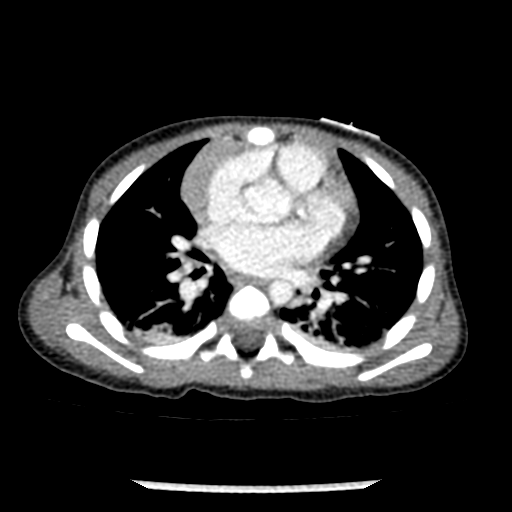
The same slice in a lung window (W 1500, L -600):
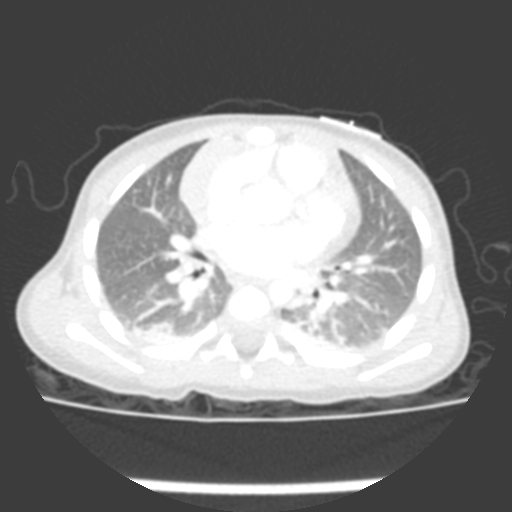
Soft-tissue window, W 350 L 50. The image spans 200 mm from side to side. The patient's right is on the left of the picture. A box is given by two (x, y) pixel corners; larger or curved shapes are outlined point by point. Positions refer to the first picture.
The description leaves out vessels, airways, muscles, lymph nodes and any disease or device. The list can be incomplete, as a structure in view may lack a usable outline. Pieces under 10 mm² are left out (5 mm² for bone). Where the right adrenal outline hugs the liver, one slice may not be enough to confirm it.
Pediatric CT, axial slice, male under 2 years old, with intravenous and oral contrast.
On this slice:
Spinal canal: (236, 327)-(259, 351). Right lung at outline (195, 140) (204, 143) (184, 175) (182, 196) (197, 228) (195, 235) (181, 244) (181, 265) (177, 272) (180, 293) (187, 303) (192, 302) (216, 268) (226, 276) (231, 293) (222, 313) (194, 332) (177, 333) (163, 327) (128, 327) (109, 307) (96, 272) (95, 248) (100, 224) (109, 209) (141, 174) (170, 151). Left lung: outline (347, 159) (364, 165) (392, 192) (407, 211) (421, 248) (421, 270) (408, 306) (389, 326) (366, 332) (350, 331) (340, 315) (345, 304) (360, 298) (347, 286) (347, 275) (365, 272) (372, 261) (367, 254) (350, 259) (342, 254) (361, 221) (359, 199) (344, 166). Heart: outline (279, 144) (302, 144) (324, 152) (347, 181) (351, 208) (340, 235) (309, 264) (278, 274) (249, 271) (230, 263) (214, 245) (208, 221) (210, 182) (218, 167) (229, 158) (254, 148). Thymus at outline (215, 140) (235, 142) (240, 145) (240, 148) (235, 153) (220, 161) (210, 173) (206, 186) (205, 220) (203, 223) (200, 223) (196, 220) (186, 204) (181, 187) (184, 176) (193, 160) (206, 145); outline (307, 138) (323, 140) (332, 144) (336, 153) (337, 161) (327, 150) (310, 143) (306, 139). Esophagus: (228, 271)-(265, 285). The bones are at outline (71, 323) (76, 323) (81, 326) (95, 339) (114, 353) (138, 365) (142, 369) (142, 371) (136, 372) (110, 357) (92, 344) (82, 340) (76, 340) (70, 337) (66, 331) (66, 327); (83, 219)-(98, 257); (83, 266)-(99, 304); (100, 312)-(127, 343); outline (142, 165) (143, 169) (136, 178) (114, 201) (111, 201) (112, 194) (119, 183) (128, 174); outline (212, 322) (215, 324) (216, 327) (215, 333) (211, 337) (202, 342) (187, 358) (157, 358) (143, 351) (144, 349) (149, 347) (174, 344) (191, 338) (204, 330); (201, 334)-(236, 361); outline (246, 286) (251, 286) (262, 293) (266, 298) (269, 307) (263, 314) (259, 316) (254, 316) (250, 319) (241, 319) (233, 315) (230, 311) (230, 302) (232, 298); (248, 127)-(273, 145); (257, 334)-(293, 363); outline (284, 324) (286, 324) (293, 332) (304, 340) (319, 348) (327, 351) (354, 354) (362, 359) (353, 365) (345, 367) (328, 367) (309, 363) (304, 359) (297, 348) (282, 334) (282, 327); outline (424, 343) (428, 343) (431, 346) (431, 349) (426, 355) (394, 365) (366, 380) (361, 380) (358, 378) (361, 374) (383, 366) (413, 348); (366, 158)-(393, 187); (384, 315)-(414, 348); (412, 208)-(430, 246); (418, 266)-(434, 302). Skin surface at outline (219, 115) (335, 120) (377, 136) (417, 167) (441, 209) (467, 325) (463, 354) (446, 375) (409, 393) (330, 403) (238, 401) (202, 394) (155, 398) (113, 391) (84, 381) (53, 366) (31, 347) (19, 322) (22, 295) (62, 243) (82, 190) (94, 170) (111, 153) (142, 134) (185, 120).